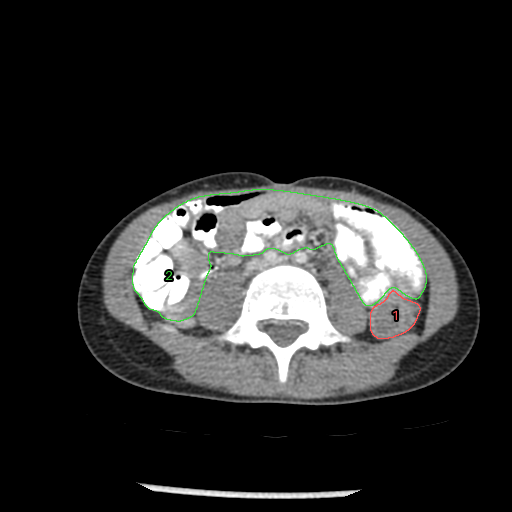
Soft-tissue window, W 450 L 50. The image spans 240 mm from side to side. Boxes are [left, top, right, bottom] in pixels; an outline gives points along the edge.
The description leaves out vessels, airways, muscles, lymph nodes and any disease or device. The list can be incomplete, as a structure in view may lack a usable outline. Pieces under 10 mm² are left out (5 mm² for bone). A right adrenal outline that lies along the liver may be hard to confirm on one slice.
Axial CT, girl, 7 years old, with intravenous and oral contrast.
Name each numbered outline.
1: large bowel
2: small bowel
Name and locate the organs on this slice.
The small bowel is at outline 252,189 335,198 377,210 403,234 418,254 426,273 425,287 420,296 411,298 392,287 377,302 365,305 332,245 327,243 290,254 274,248 243,256 211,251 208,254 211,266 192,316 176,321 149,309 133,288 132,273 133,265 157,223 175,207 192,198. Large bowel: [370, 290, 420, 338]. The bone is at outline 270,269 309,272 322,291 329,322 347,338 328,345 320,343 315,349 305,346 298,348 291,355 283,382 279,378 277,360 267,346 252,347 245,341 235,343 224,338 241,315 252,280 with a hole 267,318 302,319 309,328 292,344 280,347 256,327 258,320. Body surface (skin) at outline 232,172 250,173 282,182 319,176 353,180 395,197 427,218 459,252 475,284 479,305 478,327 463,360 447,375 425,387 388,397 331,405 243,403 163,393 129,383 105,368 84,340 77,308 82,276 95,249 121,219 148,200 192,180.